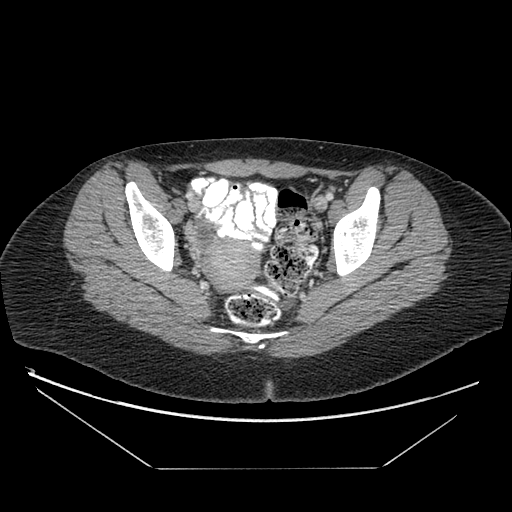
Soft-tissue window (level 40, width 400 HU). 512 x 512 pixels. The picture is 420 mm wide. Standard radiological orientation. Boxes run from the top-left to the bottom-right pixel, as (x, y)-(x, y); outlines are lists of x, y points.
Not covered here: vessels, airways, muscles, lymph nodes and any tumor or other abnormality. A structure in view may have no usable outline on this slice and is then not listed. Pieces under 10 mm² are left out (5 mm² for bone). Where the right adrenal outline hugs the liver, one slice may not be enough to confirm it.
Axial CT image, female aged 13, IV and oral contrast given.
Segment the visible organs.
Small intestine: outline (202, 177) (263, 182) (276, 189) (274, 225) (264, 247) (256, 249) (243, 239) (221, 237) (217, 234) (220, 224) (202, 215) (199, 199) (188, 187) (189, 181). Large intestine: outline (283, 186) (303, 194) (322, 225) (321, 234) (312, 242) (318, 249) (315, 263) (295, 295) (289, 298) (280, 297) (262, 287) (268, 284) (264, 264) (275, 242) (278, 223) (276, 199) (278, 189). Rectum: (224, 288)-(281, 327). Uterus and cervix: outline (222, 239) (237, 240) (245, 243) (259, 253) (260, 263) (257, 276) (250, 287) (240, 291) (222, 292) (217, 290) (206, 278) (202, 266) (206, 248) (211, 243). The gonad (ovary) is at (194, 226)-(211, 250). Skeleton: outline (130, 182) (133, 182) (137, 186) (143, 197) (168, 221) (172, 228) (174, 234) (174, 255) (173, 265) (169, 271) (163, 270) (149, 260) (138, 244) (131, 223) (129, 204) (125, 194) (126, 185); outline (212, 328) (227, 329) (230, 331) (243, 332) (247, 334) (273, 334) (279, 332) (286, 333) (275, 337) (265, 337) (252, 342) (249, 340) (246, 341) (239, 335) (236, 335) (228, 331) (212, 331); outline (371, 187) (377, 189) (380, 198) (373, 245) (367, 259) (354, 270) (342, 276) (336, 268) (333, 233) (337, 223) (363, 203) (367, 191). Outer skin contour at outline (256, 137) (303, 138) (390, 150) (441, 170) (485, 196) (510, 224) (510, 289) (499, 326) (409, 375) (367, 391) (325, 401) (276, 403) (269, 400) (231, 405) (158, 395) (55, 353) (26, 347) (16, 340) (1, 291) (0, 254) (21, 222) (43, 200) (89, 164) (123, 150) (182, 140).